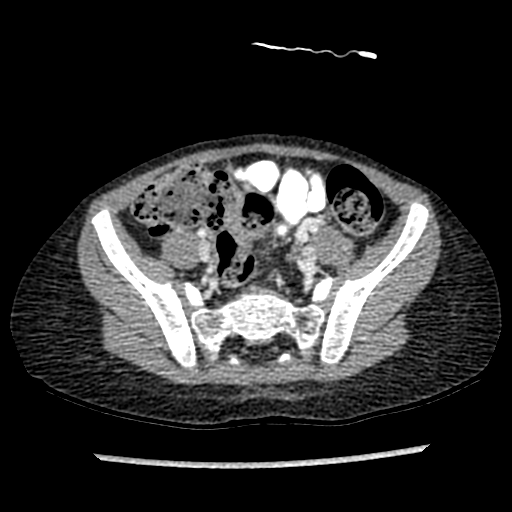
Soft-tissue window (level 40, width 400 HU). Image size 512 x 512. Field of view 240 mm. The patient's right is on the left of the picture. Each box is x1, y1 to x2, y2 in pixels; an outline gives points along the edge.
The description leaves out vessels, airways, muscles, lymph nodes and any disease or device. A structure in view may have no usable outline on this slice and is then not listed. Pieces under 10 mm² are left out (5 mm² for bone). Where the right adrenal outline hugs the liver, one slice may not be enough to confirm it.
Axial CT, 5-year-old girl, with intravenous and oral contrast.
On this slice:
Small intestine: outline [250, 159, 277, 159, 293, 167, 312, 169, 320, 177, 324, 187, 323, 208, 283, 236, 277, 236, 274, 233, 274, 215, 270, 199, 239, 184, 226, 167, 230, 162]
Large intestine: outline [194, 164, 216, 166, 237, 185, 267, 197, 273, 204, 272, 222, 259, 243, 253, 271, 235, 287, 222, 283, 210, 246, 198, 230, 180, 230, 164, 239, 156, 239, 142, 230, 134, 216, 132, 203, 156, 179, 176, 167]; outline [339, 160, 348, 161, 360, 168, 381, 192, 383, 214, 374, 229, 366, 235, 355, 236, 342, 230, 330, 215, 326, 205, 325, 177, 328, 170]
Bones: outline [102, 210, 107, 210, 115, 234, 134, 265, 148, 279, 160, 284, 169, 283, 179, 299, 195, 352, 194, 364, 190, 368, 183, 365, 173, 354, 159, 322, 151, 308, 145, 303, 145, 299, 110, 261, 92, 223, 92, 219]; x1=185 y1=283 x2=202 y2=305; outline [253, 294, 274, 296, 295, 308, 317, 306, 323, 311, 323, 321, 317, 328, 317, 337, 309, 346, 301, 348, 289, 328, 276, 331, 266, 338, 251, 340, 232, 330, 220, 341, 216, 351, 208, 349, 192, 327, 192, 314, 200, 309, 219, 310, 245, 295]; x1=230 y1=358 x2=236 y2=364; x1=280 y1=356 x2=286 y2=360; x1=312 y1=277 x2=332 y2=300; outline [414, 203, 422, 205, 428, 212, 420, 236, 406, 256, 371, 290, 372, 294, 366, 298, 361, 307, 350, 340, 342, 355, 332, 363, 322, 360, 324, 333, 336, 294, 347, 280, 362, 278, 384, 260, 399, 239]
Skin surface: outline [247, 133, 293, 134, 338, 144, 419, 182, 445, 202, 485, 254, 499, 293, 497, 337, 486, 363, 474, 376, 432, 397, 350, 419, 261, 418, 191, 425, 133, 416, 86, 403, 51, 388, 29, 370, 12, 330, 14, 297, 29, 263, 71, 211, 102, 185, 152, 158, 197, 142]